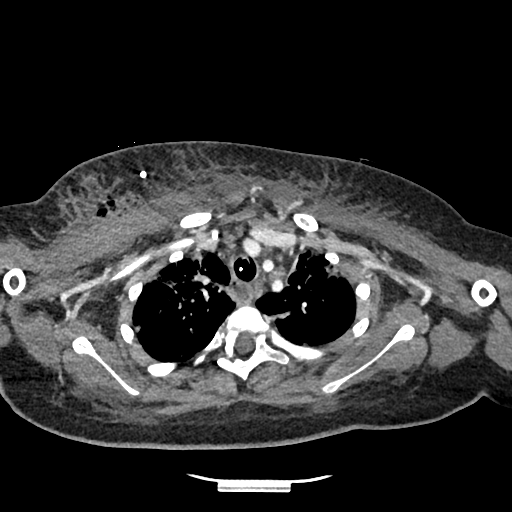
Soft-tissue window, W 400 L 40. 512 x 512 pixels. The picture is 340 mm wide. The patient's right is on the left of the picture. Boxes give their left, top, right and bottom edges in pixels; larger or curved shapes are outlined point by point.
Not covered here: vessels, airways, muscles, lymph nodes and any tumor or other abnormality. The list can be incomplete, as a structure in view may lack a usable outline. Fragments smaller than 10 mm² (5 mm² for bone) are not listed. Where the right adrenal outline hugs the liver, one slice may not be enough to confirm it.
Pediatric CT, axial slice, 13 y, male, contrast given.
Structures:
- Spinal canal: left=235, top=336, right=253, bottom=353
- Right lung: outline (184, 259) (199, 265) (192, 281) (200, 284) (198, 289) (206, 301) (210, 297) (206, 287) (210, 285) (223, 292) (234, 305) (204, 347) (186, 359) (162, 361) (153, 357) (138, 339) (140, 326) (134, 323) (134, 308) (147, 284) (160, 279) (164, 268) with a hole (170, 279) (176, 283) (172, 289) (164, 283); left=201, top=254, right=229, bottom=283
- Left lung: outline (306, 253) (323, 257) (327, 261) (327, 273) (344, 278) (351, 286) (355, 298) (355, 315) (350, 326) (340, 336) (320, 345) (290, 341) (276, 325) (276, 321) (284, 315) (264, 313) (256, 304) (263, 295) (278, 293) (288, 285) (288, 278) (295, 271) (300, 256)
- Esophagus: left=230, top=280, right=254, bottom=303
- Bones: left=3, top=268, right=25, bottom=295; outline (81, 336) (87, 339) (102, 361) (127, 385) (136, 390) (138, 393) (135, 395) (131, 394) (93, 356) (88, 353) (76, 352) (72, 346) (72, 343) (76, 338); left=120, top=324, right=133, bottom=343; left=128, top=282, right=142, bottom=300; left=148, top=363, right=174, bottom=376; left=169, top=250, right=182, bottom=261; left=180, top=212, right=210, bottom=228; outline (244, 306) (254, 308) (267, 324) (267, 329) (255, 332) (248, 329) (239, 330) (235, 337) (232, 354) (230, 356) (228, 355) (225, 349) (226, 340) (224, 336) (221, 339) (219, 345) (207, 350) (206, 347) (211, 342) (217, 332) (220, 334) (222, 333) (225, 337) (227, 335) (228, 318) (234, 312); outline (262, 334) (265, 336) (264, 341) (269, 347) (273, 350) (278, 350) (282, 352) (287, 357) (288, 359) (286, 363) (282, 363) (279, 361) (271, 361) (269, 359) (261, 361) (248, 372) (245, 379) (218, 364) (217, 361) (220, 358) (224, 358) (231, 363) (233, 363) (237, 359) (242, 361) (249, 359) (256, 349) (256, 338); outline (272, 331) (294, 346) (317, 350) (321, 354) (317, 357) (310, 359) (297, 357) (273, 341); left=294, top=214, right=317, bottom=232; outline (406, 324) (410, 325) (414, 329) (414, 333) (410, 339) (399, 340) (392, 344) (369, 365) (354, 373) (333, 391) (325, 391) (323, 389) (326, 385) (331, 382) (334, 382) (352, 374) (377, 356) (392, 340) (398, 330); left=325, top=253, right=338, bottom=263; left=353, top=317, right=368, bottom=336; left=355, top=283, right=369, bottom=300; left=471, top=279, right=496, bottom=306
- Skin surface: outline (190, 140) (249, 144) (365, 162) (429, 190) (469, 222) (509, 235) (511, 406) (482, 399) (446, 417) (420, 425) (354, 429) (288, 445) (241, 449) (95, 445) (57, 435) (20, 416) (0, 396) (0, 207) (40, 197) (73, 167) (96, 156) (142, 144)